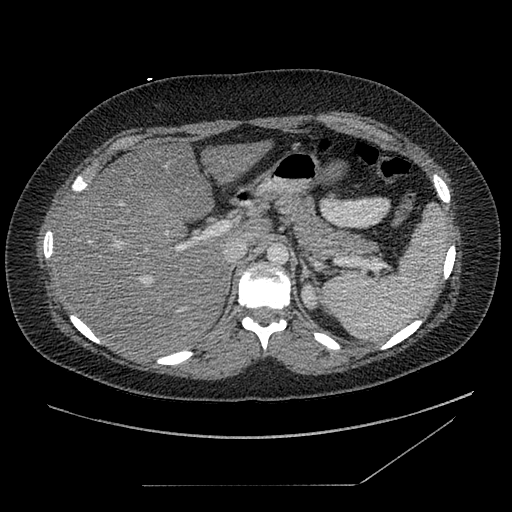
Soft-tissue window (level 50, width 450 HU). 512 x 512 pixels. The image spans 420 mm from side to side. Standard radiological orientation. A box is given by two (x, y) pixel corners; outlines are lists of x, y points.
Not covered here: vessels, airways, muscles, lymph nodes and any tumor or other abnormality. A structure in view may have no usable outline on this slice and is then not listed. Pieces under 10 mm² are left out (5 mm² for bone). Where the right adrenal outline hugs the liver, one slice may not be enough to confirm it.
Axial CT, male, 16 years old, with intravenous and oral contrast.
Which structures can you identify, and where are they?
Liver: outline (170, 141) (183, 141) (189, 145) (213, 199) (207, 214) (185, 222) (188, 236) (234, 210) (244, 221) (261, 219) (270, 227) (265, 237) (236, 262) (223, 307) (209, 329) (190, 345) (157, 358) (105, 343) (71, 305) (56, 274) (54, 231) (71, 203) (107, 166) (138, 146); outline (264, 139) (273, 140) (273, 145) (270, 150) (247, 171) (224, 185) (216, 183) (198, 158) (199, 154) (208, 146) (242, 144)
Duodenum: (233, 187)-(258, 205)
Spinal canal: (255, 306)-(273, 323)
Stomach: (266, 150)-(319, 193)
Pancreas: outline (299, 194) (310, 194) (312, 196) (315, 212) (328, 226) (371, 240) (377, 244) (377, 251) (323, 256) (311, 250) (301, 240) (281, 211) (281, 204) (286, 198)
Left adrenal gland: outline (299, 255) (301, 256) (306, 267) (313, 273) (317, 281) (318, 287) (309, 275) (305, 277) (303, 283) (300, 282) (302, 274) (302, 265) (300, 262)
Left kidney: (300, 285)-(317, 309)
Spleen: outline (432, 201) (442, 208) (447, 221) (445, 257) (433, 290) (422, 307) (393, 333) (375, 340) (355, 337) (324, 305) (320, 296) (323, 285) (329, 279) (347, 273) (356, 272) (373, 279) (390, 274) (397, 267) (425, 206)
Small intestine: (320, 196)-(391, 227)
Large intestine: outline (331, 139) (367, 140) (386, 152) (400, 153) (408, 157) (415, 164) (415, 171) (408, 177) (391, 183) (385, 183) (371, 166) (351, 155) (339, 151) (328, 152) (326, 144); (393, 190)-(415, 227)
Bones: (44, 232)-(52, 257); outline (72, 316) (75, 316) (85, 324) (98, 339) (98, 341) (93, 341) (84, 335) (72, 322); (73, 177)-(86, 190); outline (183, 351) (190, 352) (191, 354) (179, 363) (166, 364) (158, 362) (161, 358); (238, 272)-(290, 308); outline (246, 317) (250, 318) (263, 328) (267, 327) (273, 322) (279, 322) (281, 320) (284, 320) (285, 327) (279, 331) (273, 332) (268, 337) (267, 345) (264, 347) (257, 334) (245, 328) (242, 324) (242, 321); outline (316, 333) (325, 334) (331, 338) (338, 345) (338, 348) (330, 349) (318, 341) (314, 336); outline (415, 321) (419, 321) (420, 323) (411, 334) (390, 347) (383, 348) (383, 346) (396, 333); (434, 176)-(449, 201); (444, 247)-(455, 277)
Skin surface: outline (285, 68) (329, 70) (387, 86) (426, 111) (474, 162) (495, 203) (501, 247) (491, 301) (468, 340) (442, 361) (378, 387) (332, 397) (276, 403) (190, 403) (142, 397) (67, 371) (41, 355) (23, 334) (12, 310) (4, 270) (4, 248) (18, 199) (48, 153) (94, 107) (141, 84) (191, 74) (239, 74)